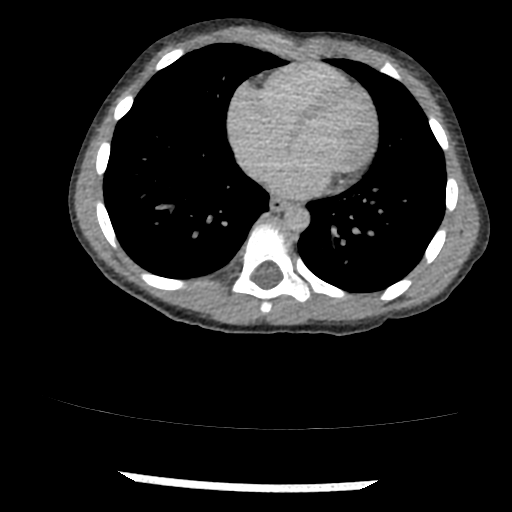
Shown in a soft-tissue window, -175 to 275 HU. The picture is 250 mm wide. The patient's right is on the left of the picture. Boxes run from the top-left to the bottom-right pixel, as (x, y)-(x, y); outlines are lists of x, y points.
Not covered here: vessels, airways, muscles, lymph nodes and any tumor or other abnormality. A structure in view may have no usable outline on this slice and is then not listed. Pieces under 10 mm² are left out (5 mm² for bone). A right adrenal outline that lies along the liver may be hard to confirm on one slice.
Transverse CT slice, 4-year-old boy, IV contrast given.
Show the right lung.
Outline (211, 44) (238, 44) (249, 49) (249, 76) (234, 89) (225, 112) (225, 139) (233, 160) (249, 179) (249, 230) (234, 255) (219, 268) (192, 277) (165, 277) (138, 264) (121, 245) (104, 201) (104, 175) (116, 125) (129, 112) (138, 93) (157, 72) (189, 52) with a hole (159, 203) (174, 203) (176, 207) (171, 213) (154, 210) (153, 207); 60.5 cm².
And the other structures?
- Spinal canal: (252, 261)-(282, 289)
- Left lung: (262, 53)-(283, 69); outline (340, 58) (365, 64) (402, 84) (425, 115) (445, 162) (445, 208) (435, 232) (420, 259) (407, 273) (374, 291) (349, 291) (325, 281) (308, 268) (298, 251) (300, 235) (312, 220) (307, 204) (337, 196) (360, 181) (372, 165) (380, 144) (380, 119) (374, 100) (355, 77) (331, 63) with a hole (333, 223) (346, 240) (344, 246) (339, 244) (338, 238) (333, 242) (330, 239) (329, 227); 44.3 cm²
- Heart: outline (302, 61) (329, 64) (366, 91) (376, 112) (377, 142) (367, 168) (352, 185) (332, 195) (294, 200) (274, 195) (244, 170) (229, 140) (227, 121) (232, 100) (242, 83) (259, 74); 39.4 cm²
- Esophagus: (270, 198)-(286, 211)
- Bones: (96, 142)-(109, 174); outline (98, 203) (101, 203) (103, 205) (109, 218) (114, 234) (115, 246) (113, 246) (106, 239) (97, 220) (96, 207); (114, 96)-(132, 119); (142, 274)-(182, 290); (156, 49)-(182, 69); outline (262, 225) (268, 225) (281, 235) (286, 250) (285, 253) (292, 265) (292, 271) (308, 289) (309, 296) (305, 300) (300, 301) (288, 294) (260, 298) (233, 290) (244, 266) (244, 255) (248, 241) (254, 230) with a hole (265, 259) (273, 260) (283, 273) (283, 279) (275, 287) (267, 290) (258, 287) (249, 279) (253, 269); (261, 302)-(271, 311); outline (298, 259) (316, 277) (339, 289) (343, 293) (343, 295) (341, 297) (333, 297) (315, 291) (311, 284) (298, 271); (381, 63)-(399, 78); (381, 280)-(410, 300); (426, 230)-(445, 262); (430, 118)-(448, 149); (446, 178)-(458, 210)
- Skin surface: outline (230, 18) (258, 20) (293, 30) (341, 32) (378, 40) (407, 54) (438, 84) (459, 125) (489, 223) (483, 251) (443, 300) (419, 313) (357, 333) (230, 333) (168, 317) (118, 287) (98, 268) (80, 243) (69, 210) (74, 165) (94, 118) (121, 77) (151, 45) (186, 26)